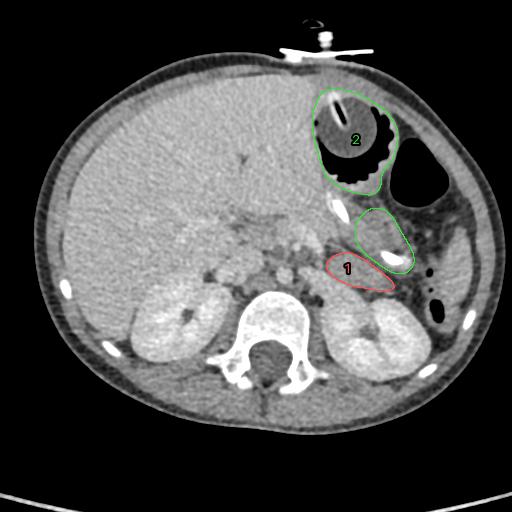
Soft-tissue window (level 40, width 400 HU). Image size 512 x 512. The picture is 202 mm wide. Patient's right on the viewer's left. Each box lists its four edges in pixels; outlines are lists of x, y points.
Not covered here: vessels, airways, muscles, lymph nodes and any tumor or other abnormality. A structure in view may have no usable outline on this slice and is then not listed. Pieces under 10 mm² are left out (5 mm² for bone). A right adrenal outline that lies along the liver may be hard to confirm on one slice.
Pediatric CT, axial slice, girl aged 7, contrast given.
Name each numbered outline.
1: small intestine
2: stomach
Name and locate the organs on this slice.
- Liver: outline (270, 75) (299, 76) (317, 86) (309, 121) (320, 173) (316, 198) (306, 207) (284, 214) (255, 213) (232, 207) (223, 218) (239, 242) (216, 266) (210, 270) (177, 267) (151, 282) (133, 312) (125, 337) (115, 338) (96, 328) (78, 304) (64, 256) (70, 196) (90, 156) (122, 124) (164, 98) (210, 82)
- Right kidney: outline (182, 268) (198, 271) (205, 283) (220, 283) (228, 289) (230, 298) (224, 319) (209, 341) (191, 355) (170, 361) (143, 357) (131, 344) (132, 326) (142, 299) (157, 280)
- Spinal canal: outline (268, 341) (277, 342) (283, 345) (287, 349) (289, 354) (289, 364) (287, 368) (282, 373) (275, 376) (267, 376) (261, 374) (255, 369) (251, 360) (251, 353) (253, 349) (258, 344)
- Pancreas: outline (317, 203) (322, 204) (328, 210) (333, 219) (337, 231) (337, 240) (335, 242) (328, 241) (308, 225) (300, 225) (290, 234) (282, 233) (279, 227) (279, 223) (282, 220) (297, 214)
- Stomach: outline (331, 88) (348, 90) (374, 102) (389, 114) (397, 128) (395, 154) (382, 173) (379, 189) (373, 194) (356, 193) (337, 186) (326, 176) (320, 163) (313, 137) (312, 113) (319, 95); outline (370, 208) (386, 210) (393, 217) (409, 244) (413, 252) (414, 262) (407, 272) (391, 272) (372, 260) (359, 248) (355, 238) (356, 222)
- Left kidney: outline (379, 299) (391, 299) (402, 304) (424, 328) (431, 344) (428, 356) (416, 369) (391, 379) (364, 377) (344, 367) (331, 353) (321, 322) (321, 312) (325, 306) (332, 302) (348, 303) (354, 308) (359, 335) (377, 342) (379, 331) (370, 305)
- Duodenum: outline (327, 187) (334, 190) (361, 208) (354, 222) (353, 237) (351, 239) (345, 239) (340, 234) (334, 216) (326, 204) (323, 192)
- Small intestine: outline (342, 252) (349, 252) (366, 260) (387, 276) (392, 281) (394, 287) (388, 291) (375, 290) (352, 286) (333, 277) (326, 268) (326, 262) (332, 256)
- Large intestine: outline (407, 135) (419, 136) (442, 162) (451, 177) (449, 191) (430, 207) (422, 209) (403, 207) (394, 202) (388, 192) (388, 171) (401, 141); outline (430, 253) (432, 253) (437, 260) (436, 286) (439, 296) (448, 304) (457, 304) (460, 309) (457, 323) (450, 333) (441, 333) (437, 331) (427, 323) (424, 316) (423, 310) (426, 298) (422, 290) (422, 267) (426, 263) (427, 257)
- Spleen: outline (459, 226) (464, 229) (467, 236) (471, 255) (471, 279) (466, 295) (458, 301) (449, 302) (445, 300) (440, 293) (438, 286) (438, 272) (442, 257) (456, 228)
- Skeleton: left=60, top=280, right=71, bottom=297; left=104, top=343, right=115, bottom=353; outline (270, 291) (287, 294) (304, 308) (309, 320) (307, 360) (317, 370) (329, 374) (326, 378) (315, 378) (297, 393) (283, 393) (280, 390) (292, 381) (287, 372) (293, 355) (285, 344) (276, 339) (257, 341) (249, 348) (250, 367) (241, 376) (251, 384) (245, 388) (229, 381) (218, 363) (207, 361) (225, 354) (233, 346) (240, 318) (246, 308) (254, 299); left=419, top=364, right=436, bottom=377; left=463, top=310, right=475, bottom=328
- Outer skin contour: outline (214, 52) (270, 52) (295, 62) (358, 62) (377, 68) (402, 82) (429, 105) (487, 179) (510, 239) (510, 246) (506, 244) (506, 263) (510, 261) (510, 268) (495, 314) (479, 348) (465, 368) (438, 395) (420, 407) (384, 423) (327, 435) (294, 435) (200, 423) (150, 407) (115, 389) (91, 371) (58, 332) (38, 283) (32, 239) (38, 195) (50, 163) (70, 133) (111, 96) (162, 66)